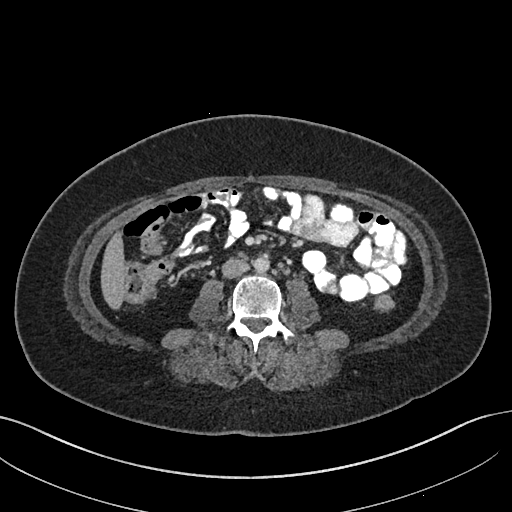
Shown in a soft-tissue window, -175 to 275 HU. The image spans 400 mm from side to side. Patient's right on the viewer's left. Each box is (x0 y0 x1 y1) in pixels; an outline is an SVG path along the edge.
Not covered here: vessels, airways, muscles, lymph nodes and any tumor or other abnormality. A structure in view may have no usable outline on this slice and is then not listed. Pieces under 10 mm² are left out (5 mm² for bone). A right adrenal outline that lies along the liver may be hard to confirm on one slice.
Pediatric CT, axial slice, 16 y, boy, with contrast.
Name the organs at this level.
Liver, small intestine and large intestine.
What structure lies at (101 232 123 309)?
Liver.
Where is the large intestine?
At (123 261 156 304); (374 294 395 313).
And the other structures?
- Small intestine: outline M222 186L234 187L240 191L241 197L236 207L245 212L249 228L224 249L230 214L222 204L209 203L205 209L216 220L210 231H199L192 238L197 245L206 243L209 249L178 257L170 273L158 280L148 264L175 250L184 235L198 221L202 211L199 209L191 213L174 214L169 219L159 235L162 246L159 255L143 253L140 250L141 239L125 237L121 232L122 227L153 206L178 196Z; outline M264 186L294 191L301 196L307 193L319 196L326 218L331 207L338 202L351 206L355 216L361 209L388 216L406 237L407 262L399 267V282L354 301L322 293L314 282V275L303 266L302 254L308 250H320L326 257L325 268L337 278L347 273L362 276L365 271L352 253L366 231L361 226L347 246L339 247L265 226L262 224L264 218L271 217L277 223L292 208L283 198H267L262 191Z
- Bones: outline M254 276L271 280L279 288L281 301L277 318L292 334L285 338L284 334L278 330L274 336H264L259 340L255 351L250 337L240 336L234 327H228L235 318L232 309L234 289L242 279Z with a hole M245 316L268 317L272 320V323L261 332L253 333L239 321Z
- Skin surface: outline M235 114L285 116L358 134L412 160L449 191L475 233L491 294V315L485 340L473 362L456 379L430 395L370 421L307 435L254 437L234 432L227 435H190L125 421L64 396L36 374L18 337L14 298L24 253L52 203L87 170L153 134L196 120Z